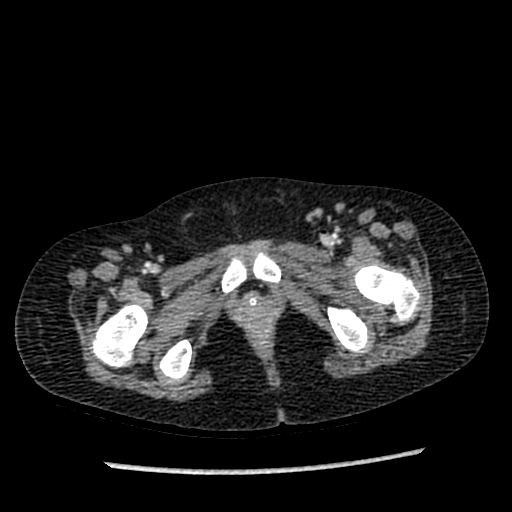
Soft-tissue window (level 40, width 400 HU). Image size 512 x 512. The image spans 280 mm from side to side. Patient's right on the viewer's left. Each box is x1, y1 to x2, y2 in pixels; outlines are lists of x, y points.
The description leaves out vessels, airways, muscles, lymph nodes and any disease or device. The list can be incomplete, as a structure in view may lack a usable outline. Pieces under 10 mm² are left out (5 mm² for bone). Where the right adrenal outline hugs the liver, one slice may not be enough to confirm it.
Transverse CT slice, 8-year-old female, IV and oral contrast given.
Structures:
- Right proximal femur: x1=93 y1=305 x2=147 y2=367
- Rectum: x1=245 y1=312 x2=273 y2=339
- Left proximal femur: outline [367, 266, 375, 266, 402, 275, 412, 283, 419, 295, 410, 316, 405, 321, 399, 319, 396, 308, 392, 302, 387, 304, 377, 301, 360, 291, 356, 284, 355, 277, 363, 267]
- Other bones: x1=160 y1=340 x2=191 y2=378; x1=222 y1=259 x2=246 y2=292; x1=253 y1=253 x2=280 y2=282; x1=328 y1=308 x2=367 y2=350
- Skin surface: outline [262, 176, 396, 188, 421, 195, 444, 209, 473, 246, 487, 285, 487, 328, 472, 359, 434, 385, 372, 411, 323, 423, 258, 431, 202, 431, 141, 421, 63, 399, 46, 391, 33, 379, 16, 342, 16, 309, 30, 271, 53, 244, 85, 228, 139, 216, 199, 186]